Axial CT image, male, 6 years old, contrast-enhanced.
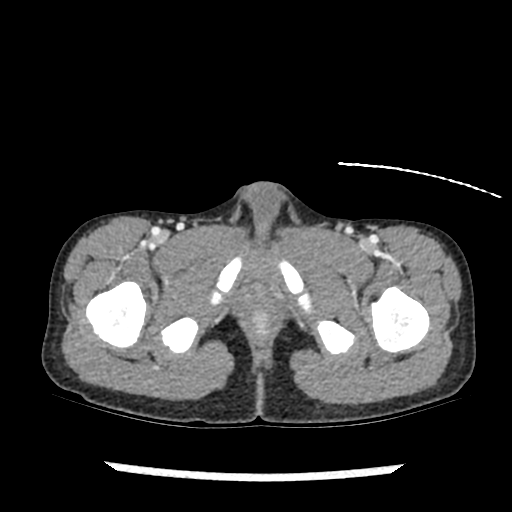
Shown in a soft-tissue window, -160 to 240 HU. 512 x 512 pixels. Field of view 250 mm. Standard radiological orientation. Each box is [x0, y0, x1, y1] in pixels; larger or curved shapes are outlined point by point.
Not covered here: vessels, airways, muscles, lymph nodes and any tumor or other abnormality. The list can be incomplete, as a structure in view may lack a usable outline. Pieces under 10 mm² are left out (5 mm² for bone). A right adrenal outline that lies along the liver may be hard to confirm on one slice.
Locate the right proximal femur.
Outline 123,282 133,282 138,286 145,303 145,312 136,339 130,345 118,346 104,340 94,331 94,326 88,318 86,309 88,303 94,297.
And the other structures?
Prostate: [247, 282, 267, 303]
Rectum: outline 260,309 264,310 267,313 269,319 269,332 267,339 263,343 257,343 254,340 251,333 249,322 249,317 252,311
Left proximal femur: outline 388,288 396,288 419,303 426,310 428,316 427,329 421,339 409,347 393,351 381,347 376,339 372,315 372,304 378,302
Other bones: outline 185,317 191,318 196,323 198,328 190,346 183,352 174,352 163,342 161,332 169,325; [212, 292, 220, 303]; outline 235,258 239,258 241,266 231,287 226,292 224,292 217,286 220,274 222,270; outline 283,261 291,265 298,273 303,284 301,291 293,293 288,288 279,265; [298, 294, 309, 309]; outline 324,320 334,322 354,336 353,343 344,352 332,353 326,348 317,329 319,323
Skin surface: outline 257,182 278,184 329,216 415,221 437,228 454,241 469,270 475,325 473,368 455,393 409,411 344,424 176,424 102,409 64,390 50,378 42,358 50,282 63,245 80,226 116,212 196,212 214,206 241,188